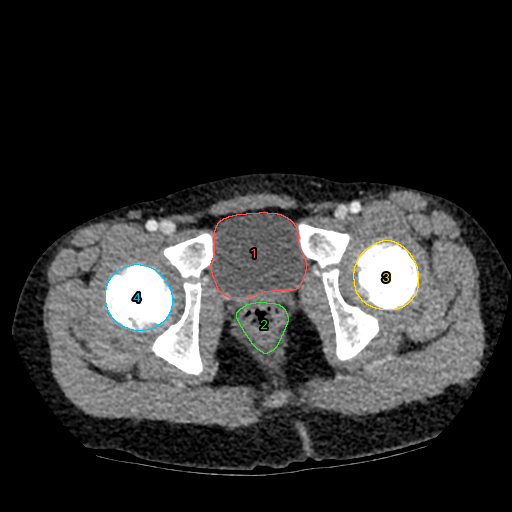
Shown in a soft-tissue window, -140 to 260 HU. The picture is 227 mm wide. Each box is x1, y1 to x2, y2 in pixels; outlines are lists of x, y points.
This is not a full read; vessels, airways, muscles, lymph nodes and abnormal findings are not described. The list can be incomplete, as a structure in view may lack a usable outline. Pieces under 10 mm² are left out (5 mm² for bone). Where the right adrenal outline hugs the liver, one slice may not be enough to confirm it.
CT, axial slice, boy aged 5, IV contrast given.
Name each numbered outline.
1: urinary bladder
2: rectum
3: left femoral head
4: right femoral head
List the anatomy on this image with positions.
| Structure | Location |
|---|---|
| Right femoral head | outline [133, 264, 146, 265, 155, 269, 165, 279, 171, 290, 172, 306, 168, 316, 163, 322, 150, 329, 133, 330, 124, 327, 111, 317, 106, 307, 105, 289, 108, 280, 119, 269] |
| Urinary bladder | outline [259, 212, 281, 214, 294, 223, 306, 261, 305, 274, 299, 287, 293, 290, 228, 297, 218, 290, 210, 268, 215, 227, 228, 216] |
| Rectum | x1=236 y1=302 x2=288 y2=353 |
| Left femoral head | outline [382, 240, 391, 240, 403, 246, 417, 266, 417, 291, 407, 304, 396, 309, 379, 309, 366, 304, 356, 293, 354, 286, 353, 272, 358, 257, 365, 249] |
| Other bones | outline [186, 283, 196, 283, 201, 289, 197, 327, 197, 343, 201, 370, 195, 374, 183, 371, 156, 354, 153, 349, 156, 339, 182, 317, 186, 303, 184, 289]; x1=164 y1=234 x2=212 y2=277; x1=299 y1=224 x2=349 y2=266; outline [331, 270, 336, 270, 338, 273, 337, 286, 344, 301, 350, 306, 356, 307, 372, 316, 378, 325, 375, 335, 355, 355, 348, 359, 341, 359, 336, 353, 334, 321, 322, 278, 325, 272] |
| Skin surface | outline [252, 173, 304, 174, 344, 182, 375, 182, 421, 190, 459, 206, 489, 236, 510, 267, 510, 302, 477, 382, 455, 414, 433, 436, 409, 447, 356, 459, 239, 471, 200, 469, 157, 463, 93, 447, 75, 435, 47, 402, 23, 360, 14, 334, 14, 315, 22, 288, 46, 249, 73, 228, 112, 210, 197, 184] |